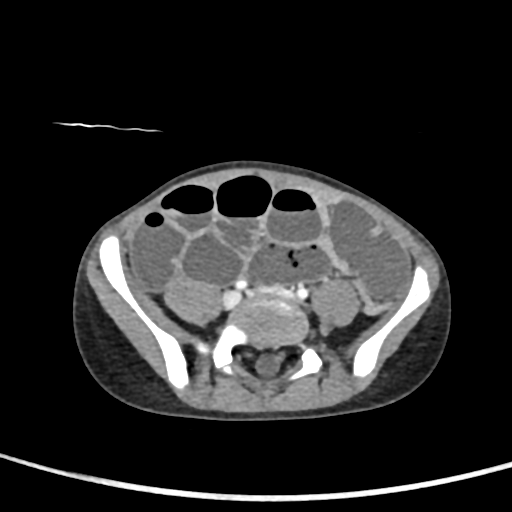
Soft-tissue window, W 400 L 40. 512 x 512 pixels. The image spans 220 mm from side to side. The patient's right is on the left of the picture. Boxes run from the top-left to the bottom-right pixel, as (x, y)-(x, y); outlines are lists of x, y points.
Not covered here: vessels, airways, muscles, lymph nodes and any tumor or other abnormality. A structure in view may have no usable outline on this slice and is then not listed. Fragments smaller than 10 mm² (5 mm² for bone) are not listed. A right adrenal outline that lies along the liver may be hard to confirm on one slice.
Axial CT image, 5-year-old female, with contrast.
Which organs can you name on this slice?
Small intestine and large intestine.
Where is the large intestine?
Outline (324, 229) (327, 232) (330, 243) (335, 252) (357, 277) (367, 293) (378, 302) (390, 303) (391, 306) (388, 309) (373, 315) (366, 315) (362, 311) (360, 300) (354, 287) (346, 276) (337, 269) (332, 257) (322, 243) (321, 239); about 2.0 cm² on this slice.
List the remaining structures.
Small intestine: outline (241, 173) (259, 174) (276, 187) (300, 186) (317, 196) (350, 200) (368, 209) (399, 236) (409, 252) (411, 275) (403, 294) (391, 302) (375, 299) (337, 252) (325, 227) (319, 241) (333, 267) (317, 281) (265, 284) (240, 279) (221, 287) (177, 277) (158, 294) (141, 288) (132, 272) (129, 246) (134, 229) (143, 216) (177, 186) (197, 183) (213, 187) (225, 178); about 45.0 cm² on this slice
Skeleton: outline (111, 236) (115, 237) (118, 241) (120, 263) (126, 285) (132, 297) (149, 319) (161, 330) (172, 336) (178, 343) (185, 360) (187, 374) (187, 383) (181, 388) (176, 387) (170, 381) (162, 349) (153, 332) (110, 283) (104, 272) (100, 259) (100, 247) (102, 242); outline (230, 325) (240, 330) (245, 335) (245, 340) (242, 343) (236, 343) (231, 347) (230, 353) (232, 360) (227, 365) (231, 371) (229, 373) (225, 371) (222, 367) (216, 366) (213, 358) (213, 351) (223, 331); (292, 349)-(321, 378); outline (418, 267) (421, 268) (427, 276) (429, 289) (427, 298) (404, 316) (389, 331) (381, 343) (375, 364) (370, 372) (364, 376) (356, 375) (354, 373) (354, 360) (358, 349) (364, 342) (379, 331) (401, 307) (412, 286) (415, 271)
Outer skin contour: outline (223, 163) (275, 163) (329, 176) (386, 206) (428, 240) (439, 255) (447, 275) (450, 322) (439, 360) (417, 388) (393, 403) (357, 413) (302, 420) (221, 422) (144, 411) (117, 399) (97, 382) (82, 359) (73, 326) (74, 286) (87, 245) (96, 232) (119, 213) (199, 169)